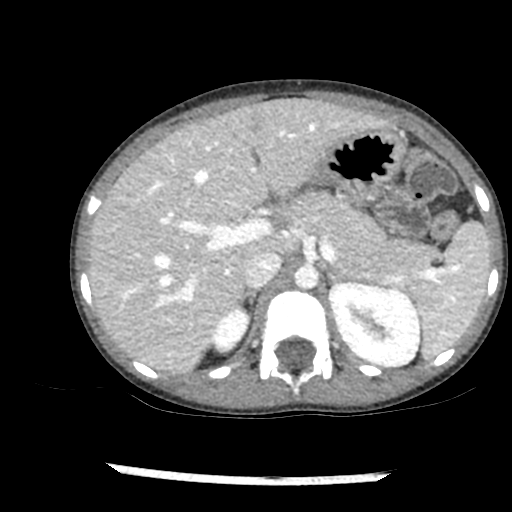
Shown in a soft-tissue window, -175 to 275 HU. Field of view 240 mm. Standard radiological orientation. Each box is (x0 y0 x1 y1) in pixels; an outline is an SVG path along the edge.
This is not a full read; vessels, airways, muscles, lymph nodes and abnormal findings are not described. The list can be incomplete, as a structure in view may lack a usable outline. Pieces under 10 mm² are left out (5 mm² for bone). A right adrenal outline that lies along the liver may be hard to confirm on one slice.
Pediatric CT, axial slice, 6-year-old boy, with intravenous contrast.
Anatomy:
| Organ or tissue | Where |
|---|---|
| Spinal canal | (276 336 315 369) |
| Liver | outline M281 98L331 102L394 124L357 131L338 139L317 159L300 187L279 193L241 219L220 224L211 231L205 245L208 251L270 234L284 236L288 249L285 254L275 249H263L245 259L242 276L247 291L213 324L209 345L197 365L184 374L157 371L126 352L105 329L96 311L88 265L89 239L96 213L124 170L153 143L208 116Z; 87.8 cm² |
| Spleen | outline M469 220L483 225L489 237L490 266L485 293L462 334L449 347L425 359L421 347V319L411 292L422 282L434 280L442 274L445 251L454 233Z; 13.9 cm² |
| Stomach | outline M378 129L396 132L405 147L396 176L378 196L361 203L331 184H319L308 178L316 163L336 142L358 132Z; 10.5 cm² |
| Pancreas | outline M308 189L331 192L375 220L394 241L405 238L439 248L441 261H432L430 266L422 269L417 275L419 282L409 292L388 285L352 280L330 281L328 273L336 261L334 246L324 235L306 232L287 205L291 197Z; 17.0 cm² |
| Small intestine | (370 183 430 238); 4.6 cm² |
| Large intestine | (403 145 459 202); (429 211 462 243); 6.7 cm² |
| Right adrenal gland | (238 289 256 308) |
| Right kidney | (211 306 250 353); 2.7 cm² |
| Left kidney | outline M344 282L394 288L412 301L419 316L420 333L416 354L409 363L395 367L381 366L365 361L350 350L340 334L328 298L330 288Z; 13.4 cm² |
| Bones | (80 274 91 304); (88 196 101 214); (133 361 157 378); (209 366 230 378); outline M287 291L306 293L320 303L325 313L331 360V374L328 378H324L320 373L315 374L302 381L296 387L297 392L294 389L300 377L313 370V359L316 353L313 342L305 337L291 335L281 339L273 350L278 360L277 371L288 374L292 385L281 377L270 375L263 379L260 376L264 340L262 336L267 313L272 300Z; (359 365 380 376); (433 349 454 365); (475 186 489 211); (487 269 498 295) |
| Skin surface | outline M277 79L352 83L413 104L440 123L467 150L495 193L510 236L509 285L487 335L473 355L446 380L415 398L372 413L351 416L284 412L240 418L199 411L159 399L129 382L100 353L82 322L70 281L72 227L82 196L105 160L135 130L185 100L231 84Z |